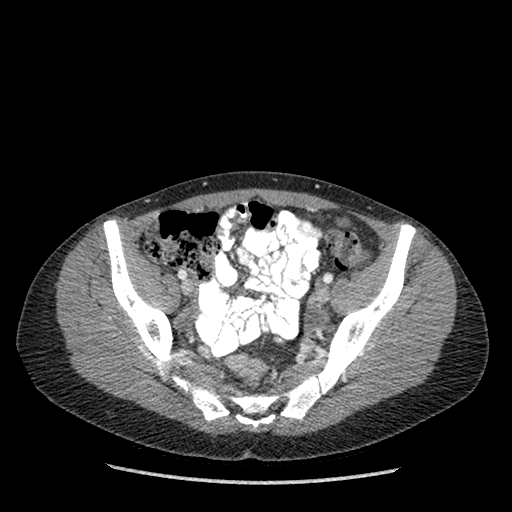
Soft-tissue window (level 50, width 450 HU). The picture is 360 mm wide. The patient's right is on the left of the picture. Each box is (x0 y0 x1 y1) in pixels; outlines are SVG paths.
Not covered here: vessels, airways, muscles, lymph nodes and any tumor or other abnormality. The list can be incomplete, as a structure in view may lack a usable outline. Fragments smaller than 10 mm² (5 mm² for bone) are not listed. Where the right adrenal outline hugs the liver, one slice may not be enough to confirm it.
Axial CT image, 16 y, girl, IV and oral contrast given.
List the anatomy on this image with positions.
| Organ or tissue | Where |
|---|---|
| Large bowel | outline M171 209L216 210L220 213L215 237L221 245L214 258L213 275L208 281L199 283L188 270L163 267L145 254L143 235L147 225L158 213Z; outline M232 354H246L261 360L267 364L268 369L255 389L248 386L240 378L230 371L224 364L225 357Z; outline M339 215L346 216L351 221L365 253L361 263L354 269L346 272L337 271L334 268L333 259L327 249L325 240L326 232L336 225L333 219Z; area 34.6 cm² |
| Small bowel | outline M251 199L289 211L314 225L321 233L317 245L320 257L311 272L308 289L299 298L298 329L292 339L265 333L216 357L198 333L199 290L215 275L216 258L223 248L217 230L224 213L230 206Z; area 67.0 cm² |
| Gonad | outline M315 306H318L323 309L326 314V322L321 327L316 329H306L304 325L305 313L309 308Z; area 2.2 cm² |
| Bone | outline M108 220L115 221L119 229L127 272L135 291L146 303L160 308L169 322L171 346L166 359L159 358L141 342L136 327L114 294L111 262L104 232V224Z; (175 378 189 389); outline M192 389L206 390L214 396H217V400L229 413L225 416L207 420L204 417L203 412L196 406L193 401L194 395L192 393Z; outline M261 395H275L277 396V398L264 410L251 412H246L239 404L232 399L233 397H257Z; outline M238 414L254 421L265 418L271 414H273L275 417L267 424L259 423L254 427L251 424H245L240 422L236 418Z; outline M403 224H408L415 232L407 253L403 286L396 302L375 327L361 353L342 370L335 383L320 395L301 419L281 415L289 402V392L308 377L320 373L328 364L330 345L342 320L349 312L366 307L380 292Z |
| Body surface (skin) | outline M242 170L286 172L325 180L398 210L428 228L452 253L483 308L489 349L485 367L473 389L434 417L377 443L335 455L275 462L251 459L218 461L159 451L108 433L50 401L32 379L17 342L18 323L26 295L46 259L81 226L117 206L186 180Z |